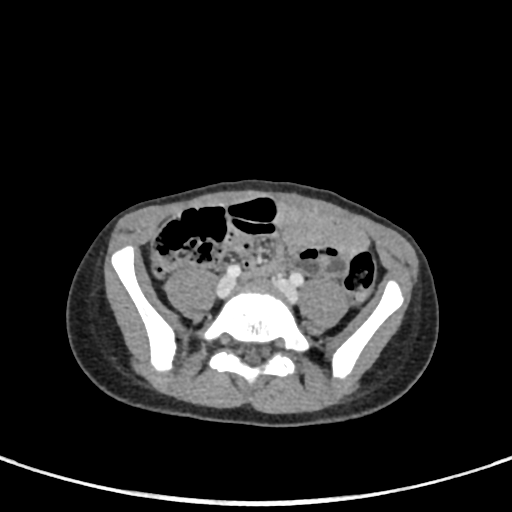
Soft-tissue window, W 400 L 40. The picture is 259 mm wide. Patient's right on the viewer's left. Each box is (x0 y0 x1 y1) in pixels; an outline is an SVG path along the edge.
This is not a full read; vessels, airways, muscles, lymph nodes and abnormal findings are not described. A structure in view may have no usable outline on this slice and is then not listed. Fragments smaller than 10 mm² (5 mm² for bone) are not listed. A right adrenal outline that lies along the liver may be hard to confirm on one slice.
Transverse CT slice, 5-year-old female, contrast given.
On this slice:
[{"structure": "large intestine", "location": ["outline M196 204H222L226 209L228 221L226 248L218 267L210 269L182 265L174 267L162 280L156 279L151 269L150 257L153 234L177 211Z", "(342 248 377 307)"]},
{"structure": "small intestine", "location": ["outline M266 195L315 212L347 218L367 233L370 243L349 257L341 277L310 276L293 268L253 276L242 267L240 259L227 250L230 225L227 205Z"]},
{"structure": "bones", "location": ["outline M126 247H130L133 250V269L141 292L173 333L175 350L171 365L167 369H157L153 365L150 354V342L144 322L112 264L114 254Z", "outline M239 294H267L280 301L291 314L307 346L304 349L288 347L281 337L268 341H244L227 332L208 338L206 336L208 329L225 305Z", "outline M221 352L233 355L243 365L258 370V373L250 380L232 371H219L215 369L210 364L211 359Z", "(265 356 293 375)", "outline M389 282H394L399 288L402 297L401 304L375 330L359 353L351 370L343 377L336 376L332 365L336 351L372 314L380 302Z"]},
{"structure": "skin surface", "location": ["outline M237 180L293 182L329 190L391 221L416 242L427 261L435 286L438 335L424 371L393 403L364 417L331 424L261 427L220 423L154 413L126 405L101 391L83 372L68 339L66 305L74 274L103 227L134 204Z"]}]